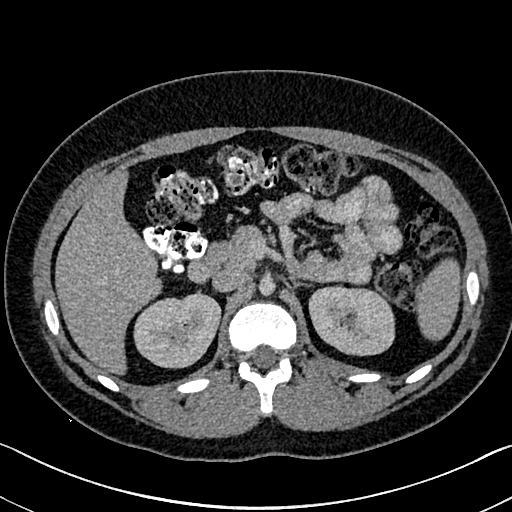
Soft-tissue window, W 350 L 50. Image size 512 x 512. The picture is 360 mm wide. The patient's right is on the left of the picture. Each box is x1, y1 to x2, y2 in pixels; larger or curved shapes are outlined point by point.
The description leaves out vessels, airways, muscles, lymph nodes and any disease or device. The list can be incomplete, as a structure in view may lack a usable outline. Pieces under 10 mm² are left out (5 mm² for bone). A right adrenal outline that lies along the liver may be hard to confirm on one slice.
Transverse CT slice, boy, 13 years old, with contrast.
On this slice:
| Organ or tissue | Where |
|---|---|
| Liver | outline [125, 170, 123, 214, 130, 228, 155, 255, 156, 274, 162, 290, 130, 318, 124, 333, 128, 371, 115, 375, 88, 358, 72, 336, 57, 296, 56, 263, 64, 239, 84, 204, 107, 180]; about 63.5 cm² on this slice |
| Right kidney | outline [194, 294, 209, 296, 221, 309, 219, 323, 208, 347, 190, 365, 167, 368, 152, 363, 138, 351, 134, 343, 133, 330, 139, 315, 164, 298, 180, 300]; about 24.7 cm² on this slice |
| Large intestine | outline [164, 162, 175, 163, 192, 176, 208, 175, 219, 195, 217, 201, 208, 204, 202, 213, 201, 225, 208, 238, 205, 253, 188, 259, 185, 271, 181, 274, 168, 274, 158, 269, 158, 258, 142, 234, 143, 229, 151, 225, 144, 211, 146, 200, 155, 190, 151, 173, 158, 164]; outline [299, 141, 311, 144, 317, 152, 340, 150, 355, 154, 360, 158, 363, 170, 353, 177, 342, 175, 339, 191, 334, 195, 308, 193, 287, 177, 281, 165, 278, 170, 280, 185, 277, 188, 264, 189, 256, 184, 247, 194, 230, 197, 220, 187, 220, 168, 215, 154, 222, 145, 239, 142, 251, 149, 266, 143, 277, 152, 283, 152]; outline [423, 200, 435, 202, 442, 208, 442, 223, 456, 232, 462, 245, 462, 252, 460, 255, 446, 253, 432, 265, 420, 282, 415, 310, 406, 311, 376, 289, 374, 275, 384, 264, 406, 260, 412, 255, 414, 245, 404, 239, 402, 230, 404, 224, 414, 216, 417, 205]; about 79.7 cm² on this slice |
| Duodenum | x1=187 y1=257 x2=219 y2=283; about 3.2 cm² on this slice |
| Pancreas | outline [245, 224, 251, 224, 258, 228, 264, 238, 264, 240, 262, 240, 255, 236, 251, 237, 247, 243, 248, 250, 255, 260, 255, 271, 246, 272, 238, 268, 221, 268, 220, 263, 217, 260, 207, 255, 210, 243, 214, 240, 229, 240, 235, 231]; about 7.8 cm² on this slice |
| Spinal canal | x1=253 y1=345 x2=275 y2=368 |
| Small intestine | outline [368, 174, 383, 177, 393, 187, 395, 200, 401, 207, 397, 226, 403, 241, 402, 248, 393, 254, 379, 252, 373, 258, 372, 277, 366, 285, 323, 284, 293, 277, 286, 266, 279, 227, 263, 213, 261, 202, 277, 201, 293, 193, 335, 200] with a hole [309, 210, 321, 219, 344, 226, 342, 233, 331, 235, 332, 241, 342, 251, 339, 261, 325, 258, 318, 249, 309, 250, 303, 262, 295, 259, 288, 225]; about 43.5 cm² on this slice |
| Left adrenal gland | x1=292 y1=281 x2=314 y2=288 |
| Left kidney | outline [327, 286, 364, 288, 380, 294, 393, 312, 395, 336, 392, 344, 374, 355, 354, 356, 343, 353, 322, 340, 313, 325, 308, 303, 317, 290]; about 24.4 cm² on this slice |
| Spleen | outline [449, 255, 455, 256, 461, 271, 459, 307, 448, 334, 441, 341, 431, 342, 424, 338, 419, 328, 418, 296, 429, 272, 441, 259]; about 14.5 cm² on this slice |
| Skeleton | x1=45 y1=301 x2=58 y2=333; x1=98 y1=376 x2=118 y2=390; x1=178 y1=379 x2=208 y2=392; outline [255, 304, 271, 304, 284, 310, 295, 324, 295, 341, 283, 349, 266, 343, 260, 343, 247, 351, 235, 347, 230, 339, 230, 324, 241, 309]; outline [286, 358, 289, 361, 291, 369, 289, 378, 275, 385, 271, 396, 271, 411, 262, 411, 260, 408, 261, 403, 258, 389, 253, 382, 244, 379, 240, 375, 238, 370, 240, 364, 242, 362, 245, 362, 249, 366, 249, 370, 251, 372, 255, 372, 262, 378, 264, 378, 271, 371, 278, 369, 280, 366, 280, 362]; x1=350 y1=374 x2=379 y2=381; outline [428, 365, 430, 366, 428, 372, 421, 378, 412, 382, 408, 382, 406, 380, 414, 372]; x1=466 y1=272 x2=477 y2=303 |
| Outer skin contour | outline [228, 70, 319, 72, 389, 90, 425, 109, 453, 131, 495, 184, 511, 219, 510, 340, 479, 386, 434, 425, 376, 449, 331, 459, 268, 455, 244, 461, 186, 461, 130, 447, 92, 431, 59, 407, 26, 368, 12, 339, 2, 301, 2, 258, 16, 209, 36, 173, 71, 133, 122, 98, 170, 80] |